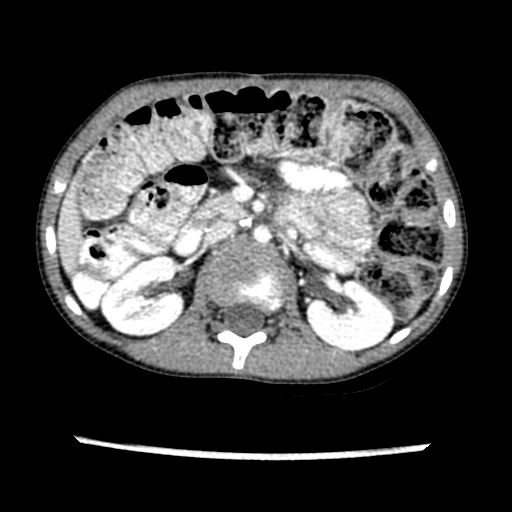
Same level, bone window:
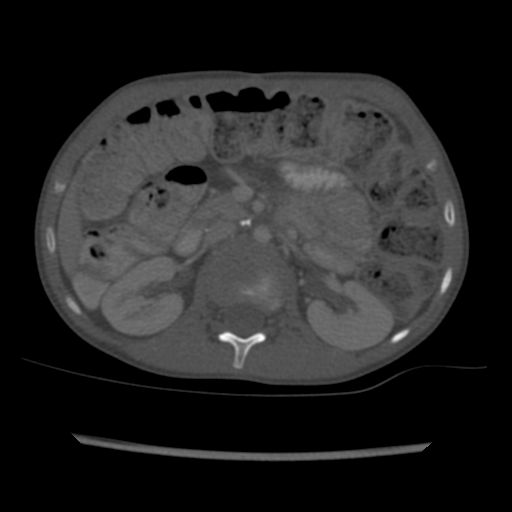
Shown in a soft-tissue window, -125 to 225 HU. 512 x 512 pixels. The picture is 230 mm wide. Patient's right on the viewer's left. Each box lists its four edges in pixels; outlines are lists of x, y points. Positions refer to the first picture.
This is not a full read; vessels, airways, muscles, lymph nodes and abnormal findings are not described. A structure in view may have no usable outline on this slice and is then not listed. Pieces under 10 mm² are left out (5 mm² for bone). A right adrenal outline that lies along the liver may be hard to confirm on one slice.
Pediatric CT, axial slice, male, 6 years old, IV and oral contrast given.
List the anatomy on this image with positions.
Spinal canal: left=223, top=305, right=263, bottom=335
Liver: left=58, top=180, right=82, bottom=275
Pancreas: outline (226, 189) (230, 190) (229, 194) (231, 198) (249, 212) (249, 217) (245, 221) (235, 222) (228, 220) (221, 215) (218, 208) (217, 197)
Duodenum: outline (208, 201) (215, 206) (215, 214) (207, 223) (198, 247) (195, 251) (188, 255) (177, 254) (174, 251) (174, 243) (178, 232) (199, 207)
Small intestine: outline (307, 158) (325, 161) (341, 171) (370, 206) (374, 222) (371, 243) (349, 275) (340, 275) (317, 265) (303, 248) (300, 232) (294, 227) (282, 226) (274, 216) (279, 194) (291, 188) (278, 175) (276, 165) (280, 161)
Large intestine: outline (232, 86) (296, 90) (364, 102) (382, 110) (390, 118) (398, 137) (414, 151) (421, 163) (445, 234) (437, 285) (413, 319) (401, 320) (356, 276) (358, 266) (371, 255) (380, 215) (348, 175) (332, 162) (314, 156) (279, 159) (247, 155) (240, 162) (229, 165) (207, 154) (201, 161) (209, 177) (205, 194) (181, 223) (167, 251) (146, 255) (127, 266) (103, 289) (94, 310) (84, 308) (72, 286) (71, 277) (82, 251) (86, 230) (104, 227) (106, 223) (88, 219) (80, 207) (77, 171) (83, 158) (115, 121) (140, 104) (177, 94)
Right kidney: outline (157, 256) (172, 258) (176, 263) (175, 273) (168, 280) (154, 280) (143, 294) (152, 298) (168, 292) (177, 293) (183, 301) (181, 313) (170, 326) (155, 333) (147, 335) (123, 333) (113, 327) (104, 316) (101, 309) (102, 298) (107, 289) (123, 274) (141, 262)
Left kidney: outline (347, 281) (355, 281) (364, 286) (391, 311) (394, 317) (394, 325) (387, 336) (364, 349) (346, 350) (330, 345) (315, 333) (308, 320) (308, 303) (314, 297) (323, 298) (335, 312) (343, 312) (347, 305) (347, 298) (342, 287)
Bones: left=46, top=227, right=55, bottom=253; left=56, top=183, right=63, bottom=190; left=66, top=296, right=81, bottom=314; outline (226, 330) (234, 333) (241, 338) (246, 338) (260, 331) (263, 332) (266, 336) (266, 338) (262, 342) (256, 343) (250, 348) (241, 368) (235, 368) (232, 364) (234, 361) (233, 346) (227, 342) (221, 341) (218, 338) (218, 334); outline (262, 274) (275, 290) (272, 295) (268, 295) (267, 297) (271, 300) (275, 298) (278, 300) (279, 305) (272, 309) (270, 308) (271, 304) (268, 301) (260, 299) (257, 296) (251, 297) (240, 292) (240, 289) (245, 288) (245, 285) (251, 287) (257, 284) (262, 277); left=390, top=328, right=409, bottom=343; left=439, top=267, right=452, bottom=294; left=443, top=200, right=455, bottom=226
Skin surface: outline (189, 72) (368, 74) (392, 83) (411, 100) (449, 160) (461, 193) (467, 225) (467, 260) (457, 293) (438, 324) (420, 342) (386, 365) (347, 381) (316, 386) (283, 386) (153, 373) (99, 349) (67, 324) (46, 292) (36, 257) (36, 215) (50, 167) (75, 129) (113, 93) (145, 78)